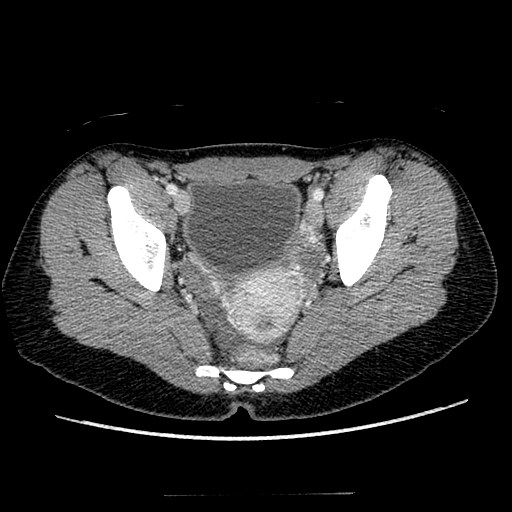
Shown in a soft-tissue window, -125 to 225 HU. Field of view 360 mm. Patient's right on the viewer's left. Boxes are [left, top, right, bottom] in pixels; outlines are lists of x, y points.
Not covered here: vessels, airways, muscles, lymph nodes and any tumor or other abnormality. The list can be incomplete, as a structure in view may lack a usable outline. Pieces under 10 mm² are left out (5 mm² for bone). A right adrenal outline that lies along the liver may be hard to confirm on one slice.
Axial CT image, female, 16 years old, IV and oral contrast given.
On this slice:
[{"structure": "urinary bladder", "location": ["outline 234,179 289,181 299,189 301,201 298,226 282,261 228,288 196,259 184,237 183,223 192,204 188,184"]},
{"structure": "rectum", "location": ["[226, 345, 280, 366]"]},
{"structure": "uterus and cervix", "location": ["outline 292,259 301,270 305,286 305,297 293,327 283,339 270,346 258,346 245,340 232,327 218,290 235,289 281,268"]},
{"structure": "gonads (ovaries)", "location": ["[182, 265, 210, 295]", "[297, 242, 323, 274]"]},
{"structure": "bones", "location": ["outline 115,186 122,186 128,191 134,209 156,227 165,239 163,273 161,284 156,291 142,285 129,272 116,248 112,231 112,215 108,203 108,194", "[196, 366, 218, 377]", "[224, 383, 235, 389]", "outline 229,370 262,372 263,374 255,382 257,384 261,384 263,388 260,391 257,391 253,388 252,384 234,382 226,374 226,372", "[270, 368, 293, 378]", "outline 378,174 386,179 391,188 383,239 367,269 355,282 347,285 341,279 338,267 336,233 339,227 357,210 370,179"]},
{"structure": "skin surface", "location": ["outline 370,138 391,138 411,144 435,158 454,176 482,227 497,273 495,304 487,320 469,338 413,379 372,401 311,419 266,423 239,412 223,421 181,421 138,413 110,403 54,377 29,362 20,352 1,295 1,276 39,196 56,176 84,153 118,142 166,149 238,142 323,148"]}]